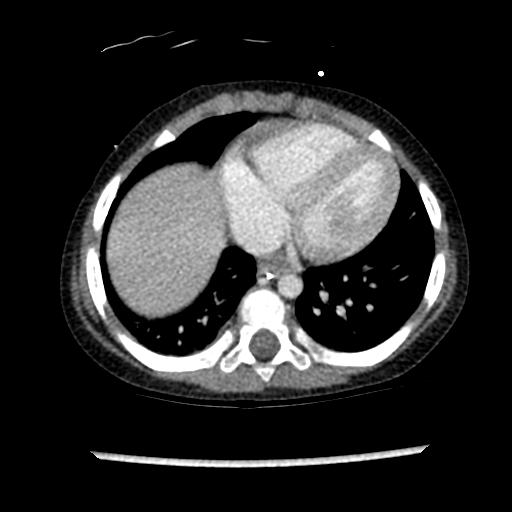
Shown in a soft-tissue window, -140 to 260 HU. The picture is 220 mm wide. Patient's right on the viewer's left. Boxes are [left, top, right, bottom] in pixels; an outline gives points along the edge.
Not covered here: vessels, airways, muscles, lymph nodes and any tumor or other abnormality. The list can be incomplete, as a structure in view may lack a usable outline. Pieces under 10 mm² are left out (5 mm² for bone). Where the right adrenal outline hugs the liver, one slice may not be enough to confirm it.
Axial CT, male aged 2, IV contrast given.
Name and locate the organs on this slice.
[{"structure": "liver", "location": ["outline 188,162 199,164 216,176 227,241 208,279 189,302 165,315 143,315 124,300 113,282 107,258 110,230 124,199 138,183 161,168"]},
{"structure": "right lung", "location": ["outline 108,287 111,289 118,302 127,313 121,314 118,311 117,304 114,303 110,298 111,297 108,292", "outline 241,112 252,114 255,120 236,133 223,146 214,161 211,163 202,162 199,165 194,165 187,159 166,162 138,178 122,192 134,170 150,154 175,141 188,129 203,120", "[151, 324, 172, 342]", "outline 230,248 240,250 253,259 254,279 240,296 233,311 217,327 214,336 209,341 202,344 189,342 184,335 184,320 191,314 197,301 211,283 224,252 with a hole 204,310 210,317 208,324 203,328 194,319 199,312"]},
{"structure": "heart", "location": ["outline 290,118 322,122 348,130 381,149 395,165 398,186 389,215 374,236 349,255 320,263 279,261 243,249 230,233 218,184 219,165 226,147 244,130 260,122"]},
{"structure": "vertebral canal", "location": ["[250, 332, 276, 356]"]},
{"structure": "esophagus", "location": ["[261, 265, 279, 283]"]},
{"structure": "left lung", "location": ["outline 403,174 415,188 431,228 433,249 429,272 417,304 394,330 381,339 370,334 354,342 352,338 360,335 352,327 338,335 329,330 316,337 303,325 296,312 298,299 307,290 315,293 319,301 309,305 311,313 318,319 331,306 331,292 344,292 346,294 333,306 333,312 347,324 349,311 356,307 349,287 351,275 360,276 360,298 364,297 364,290 382,287 376,279 381,277 378,273 369,277 376,270 375,263 367,259 355,266 354,260 390,222 400,197 with a hole 366,301 371,301 376,307 371,316 363,309"]},
{"structure": "bone", "location": ["outline 91,248 93,248 97,255 105,295 105,302 102,306 104,316 99,312 94,303 87,280 86,258 88,251", "outline 116,176 119,176 120,178 115,195 111,201 103,222 99,229 97,230 93,225 94,210 102,192", "outline 227,331 231,334 232,339 216,361 209,367 188,371 161,371 153,369 134,356 118,336 119,334 122,334 147,350 162,356 187,357 208,349", "[155, 130, 174, 146]", "outline 258,290 267,290 273,293 283,304 284,311 281,322 287,328 287,336 290,342 303,354 307,355 310,363 306,368 300,369 289,360 277,364 271,362 279,351 281,344 276,334 266,327 261,327 255,331 249,340 248,349 255,360 253,363 241,361 228,372 220,367 222,360 240,342 240,330 248,324 242,314 244,300", "[256, 367, 273, 380]", "[297, 329, 307, 346]", "outline 406,326 409,326 410,329 403,341 390,354 372,365 334,365 322,360 316,360 312,354 316,354 319,358 321,358 323,356 323,349 334,353 357,353 366,351 383,343", "[369, 130, 390, 151]", "[419, 183, 440, 228]", "outline 439,254 442,254 444,258 444,276 439,292 432,304 429,306 428,301 425,297 425,292 432,265"]},
{"structure": "body surface (skin)", "location": ["outline 254,79 321,84 371,100 391,113 416,137 451,188 467,242 467,292 447,333 418,364 399,377 352,391 285,401 188,399 141,389 116,378 82,349 68,327 60,297 64,243 75,211 105,159 143,117 179,94 207,84"]}]